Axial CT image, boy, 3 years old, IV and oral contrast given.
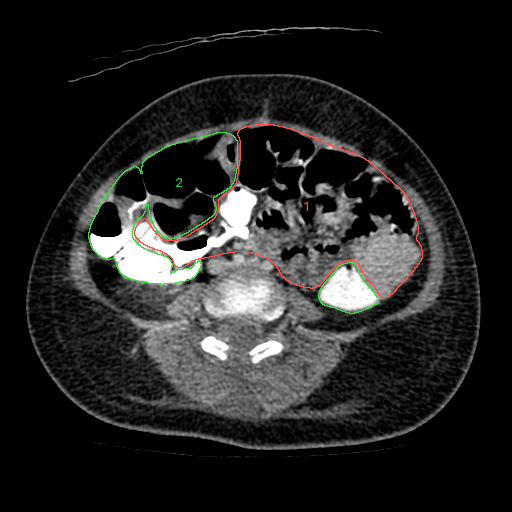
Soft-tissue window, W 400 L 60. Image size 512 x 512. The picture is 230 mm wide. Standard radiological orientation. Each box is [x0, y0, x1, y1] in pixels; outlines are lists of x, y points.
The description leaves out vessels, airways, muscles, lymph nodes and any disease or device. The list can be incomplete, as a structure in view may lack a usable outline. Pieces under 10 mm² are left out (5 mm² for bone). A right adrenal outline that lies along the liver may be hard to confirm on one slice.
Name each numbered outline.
1: small intestine
2: large intestine
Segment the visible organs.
Large intestine: outline 216,132 229,133 237,140 237,168 231,186 213,198 215,213 188,232 169,239 154,227 147,204 132,230 133,238 142,247 171,260 172,272 190,268 199,260 198,272 191,279 163,284 136,281 122,275 115,260 98,255 89,242 90,224 102,199 125,170 133,166 140,170 142,162 155,152 177,142; outline 347,262 352,262 357,266 361,277 378,299 377,303 371,307 354,313 324,305 318,298 318,293 323,283 339,265; 30.1 cm²
Small intestine: outline 256,124 291,128 357,154 404,192 417,221 416,239 421,246 422,258 392,294 381,297 353,260 341,262 318,286 310,288 286,280 269,259 255,253 228,252 177,267 168,255 135,237 135,227 143,218 165,240 180,239 211,220 218,210 218,199 236,182 240,159 237,132; 52.8 cm²
Bones: [201, 336, 228, 359]; outline 225,278 232,280 238,285 252,289 262,279 274,279 275,290 273,297 264,308 266,310 274,310 282,305 284,307 283,314 274,322 261,322 248,315 235,315 224,318 215,316 206,310 203,305 204,303 213,305 217,302 214,294 214,285 219,280; [250, 340, 282, 362]
Skin surface: outline 256,73 319,78 375,106 401,127 429,158 463,220 479,279 480,319 475,351 465,377 449,401 429,420 406,434 348,447 255,451 199,439 141,433 100,420 75,404 53,381 36,353 26,316 26,292 32,260 52,212 85,163 126,120 167,92 213,76